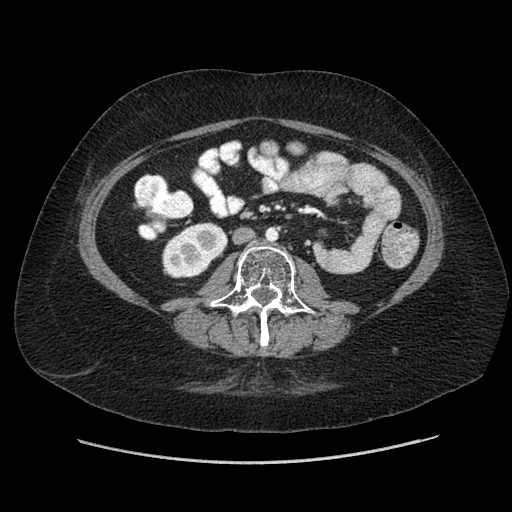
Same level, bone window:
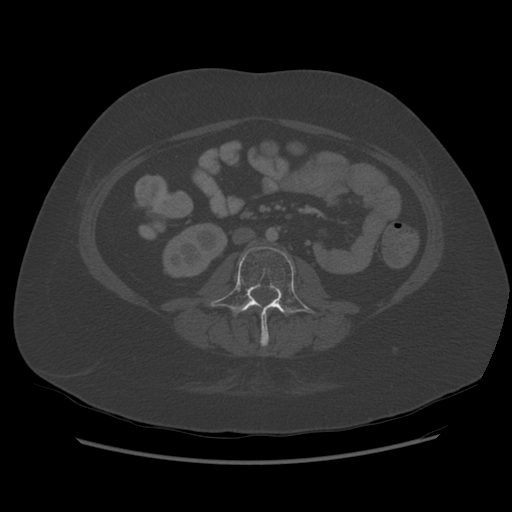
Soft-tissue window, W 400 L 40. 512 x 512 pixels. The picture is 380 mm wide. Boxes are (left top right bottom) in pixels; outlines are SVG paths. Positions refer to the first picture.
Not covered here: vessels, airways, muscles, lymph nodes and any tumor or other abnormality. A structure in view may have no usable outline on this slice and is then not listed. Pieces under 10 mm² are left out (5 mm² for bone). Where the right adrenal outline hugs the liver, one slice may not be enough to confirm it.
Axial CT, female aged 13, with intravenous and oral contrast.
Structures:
- Large intestine: outline M150 172L161 174L165 178L167 188L170 191L182 190L186 192L191 198L192 209L187 215L169 220L155 239L145 240L138 231V227L143 219L134 208L132 200L135 183L144 174Z; (259 139 306 157); (381 221 419 269)
- Right kidney: outline M203 223L215 224L225 234L226 242L221 252L197 274L179 277L168 275L162 262V255L167 243L185 229Z
- Small intestine: outline M234 139H237L240 143L238 161L232 165H227L222 161L221 171L214 178L224 194L239 196L243 198L245 204L238 212L226 217H219L211 211L209 198L193 182L190 172L197 166L198 158L206 150L218 147Z; outline M252 146L265 158L284 157L291 170L314 152L331 151L345 156L350 164H371L388 177L389 183L399 191L400 211L381 229L367 266L352 273L332 274L318 264L311 245L320 239L325 249H347L362 231L363 219L369 211L349 193L340 194V202L334 207L321 197L304 193L279 191L264 194L262 174L247 160Z
- Skeleton: outline M260 245H269L287 256L294 270L293 290L310 310L308 312L302 310L282 312L277 308H268L265 321L268 333L266 345L260 343L262 332L260 307L250 306L243 311L235 312L224 305H211L214 300L227 296L236 286L238 264L244 252L252 246Z with a hole M262 284H266L278 293L263 307L250 294L253 289Z
- Outer skin contour: outline M206 68L256 74L317 70L350 76L393 96L430 131L463 174L479 202L510 285L497 338L483 371L475 380L417 409L362 425L325 431L260 434L161 427L109 413L51 383L28 364L18 346L14 327L16 290L30 236L61 169L96 120L122 96L156 78Z